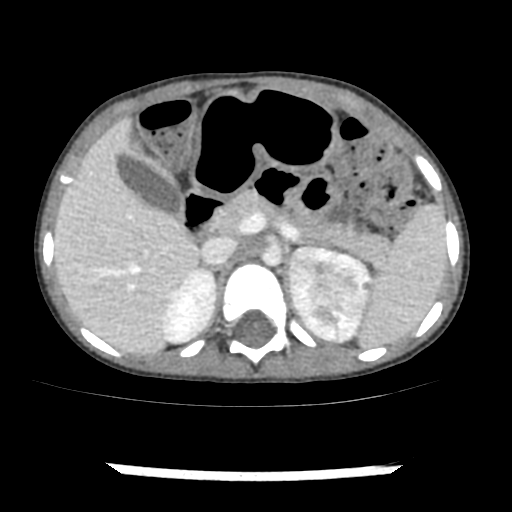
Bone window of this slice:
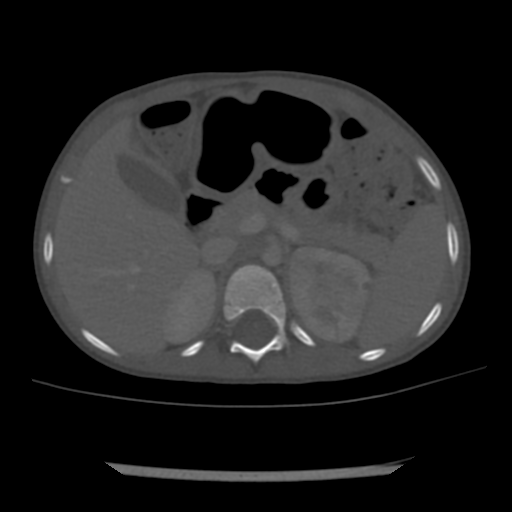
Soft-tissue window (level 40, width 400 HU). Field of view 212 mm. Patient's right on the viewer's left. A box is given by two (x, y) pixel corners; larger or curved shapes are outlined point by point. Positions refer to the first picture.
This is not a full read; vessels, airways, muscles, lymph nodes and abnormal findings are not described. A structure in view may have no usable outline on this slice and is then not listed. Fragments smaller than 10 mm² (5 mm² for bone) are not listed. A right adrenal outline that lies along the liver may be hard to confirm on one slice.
CT, axial slice, 3 y, girl, contrast-enhanced.
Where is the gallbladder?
Outline (120, 151) (129, 153) (150, 164) (176, 185) (182, 197) (181, 210) (177, 216) (152, 207) (124, 187) (114, 167) (114, 156); 4.2 cm².
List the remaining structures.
- Spinal canal: outline (249, 310) (260, 310) (275, 328) (274, 335) (265, 344) (257, 348) (250, 347) (239, 341) (234, 336) (232, 330) (233, 326) (240, 317)
- Liver: outline (127, 116) (142, 146) (173, 177) (143, 157) (120, 148) (112, 156) (113, 170) (120, 185) (146, 207) (177, 221) (198, 252) (196, 262) (184, 273) (163, 308) (161, 331) (165, 345) (157, 351) (136, 354) (112, 346) (78, 317) (64, 294) (54, 262) (58, 211) (80, 164) (100, 135); 33.8 cm²
- Spleen: outline (431, 203) (441, 210) (445, 232) (445, 265) (438, 294) (421, 321) (408, 333) (383, 345) (363, 348) (358, 337) (372, 301) (376, 278) (388, 267) (395, 241) (405, 223) (422, 206); 12.6 cm²
- Stomach: outline (261, 86) (272, 86) (311, 98) (332, 112) (335, 133) (327, 156) (318, 166) (310, 168) (285, 168) (266, 163) (239, 193) (230, 198) (195, 189) (190, 183) (189, 168) (198, 118) (205, 103) (221, 90) (236, 88) (250, 93); 20.0 cm²
- Pancreas: outline (246, 194) (252, 194) (273, 208) (284, 213) (286, 219) (279, 221) (262, 211) (254, 210) (244, 215) (238, 223) (238, 227) (242, 236) (233, 236) (218, 232) (215, 228) (215, 223) (220, 211) (234, 198); outline (334, 225) (378, 234) (387, 239) (391, 244) (391, 250) (386, 265) (380, 270) (376, 269) (349, 251) (331, 244) (325, 238) (324, 231) (328, 226); 5.4 cm²
- Duodenum: outline (190, 189) (198, 193) (218, 198) (224, 202) (213, 218) (212, 233) (201, 242) (197, 242) (195, 240) (184, 226) (180, 218) (185, 204) (185, 194); 2.5 cm²
- Small intestine: outline (267, 165) (290, 171) (307, 171) (327, 166) (344, 198) (367, 228) (328, 223) (322, 231) (324, 242) (301, 237) (299, 228) (285, 211) (250, 189) (253, 181); 8.3 cm²
- Large intestine: outline (180, 96) (195, 100) (197, 115) (187, 166) (176, 172) (157, 158) (145, 144) (136, 127) (136, 113) (150, 103); outline (345, 115) (361, 118) (376, 128) (404, 153) (411, 165) (414, 194) (420, 204) (391, 234) (375, 228) (357, 211) (328, 162) (336, 143) (338, 124); 17.7 cm²
- Right kidney: outline (198, 267) (208, 268) (215, 278) (217, 292) (215, 309) (208, 323) (192, 339) (180, 344) (171, 343) (165, 339) (163, 331) (166, 308) (188, 273); 5.0 cm²
- Left kidney: outline (303, 246) (346, 254) (360, 262) (372, 276) (373, 288) (361, 325) (347, 342) (333, 343) (314, 335) (304, 326) (293, 307) (287, 281) (289, 260) (292, 251); 11.1 cm²
- Bones: (43, 233)-(53, 264); outline (82, 328) (88, 330) (97, 336) (114, 349) (119, 355) (112, 355) (92, 345) (83, 336) (81, 332); (180, 340)-(203, 356); outline (248, 263) (257, 264) (274, 276) (286, 309) (283, 330) (287, 343) (279, 350) (266, 352) (256, 362) (241, 352) (231, 352) (230, 346) (233, 341) (236, 341) (249, 348) (261, 348) (278, 332) (274, 321) (258, 308) (247, 309) (236, 318) (228, 320) (223, 309) (224, 295) (231, 276) (238, 268); (290, 321)-(315, 346); (359, 347)-(385, 361); (416, 156)-(440, 190); (416, 302)-(442, 336); (445, 222)-(459, 264)
- Skin surface: outline (212, 72) (288, 72) (346, 82) (388, 106) (433, 152) (449, 176) (463, 210) (469, 241) (469, 267) (463, 297) (453, 318) (428, 346) (401, 363) (347, 379) (310, 383) (211, 383) (144, 377) (120, 371) (84, 351) (62, 329) (44, 299) (34, 259) (38, 208) (58, 157) (82, 122) (111, 98) (162, 80)